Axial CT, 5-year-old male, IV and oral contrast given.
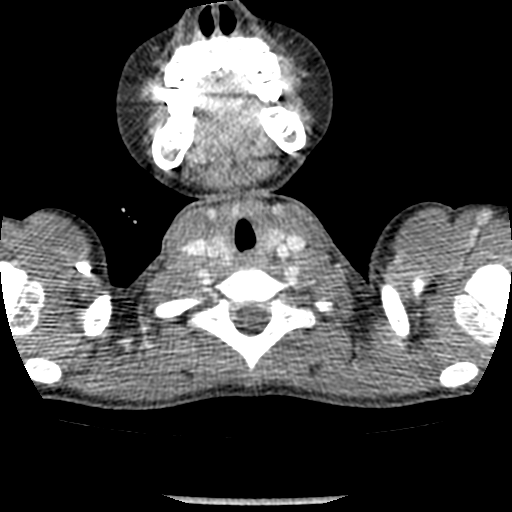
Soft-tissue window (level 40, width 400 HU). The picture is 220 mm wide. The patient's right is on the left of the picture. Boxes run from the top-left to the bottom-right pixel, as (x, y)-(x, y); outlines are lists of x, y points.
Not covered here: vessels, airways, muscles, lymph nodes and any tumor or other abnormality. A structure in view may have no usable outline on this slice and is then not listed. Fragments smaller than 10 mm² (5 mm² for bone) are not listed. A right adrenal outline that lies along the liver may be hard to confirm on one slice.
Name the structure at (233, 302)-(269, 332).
Vertebral canal.
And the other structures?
Esophagus: (233, 249)-(268, 268)
Bone: (1, 261)-(44, 336); (25, 358)-(61, 382); (83, 295)-(110, 335); outline (198, 33) (207, 41) (213, 35) (259, 40) (274, 54) (279, 67) (277, 79) (286, 86) (281, 88) (274, 101) (265, 102) (246, 88) (245, 85) (251, 82) (245, 74) (239, 76) (232, 69) (220, 67) (202, 77) (202, 82) (197, 85) (197, 98) (201, 101) (192, 112) (196, 119) (193, 139) (179, 164) (165, 170) (155, 162) (152, 145) (156, 132) (166, 124) (170, 114) (168, 105) (156, 96) (154, 89) (169, 88) (165, 82) (166, 66) (179, 48) (201, 39); (156, 298)-(197, 317); outline (224, 299) (228, 303) (227, 311) (231, 322) (240, 333) (246, 336) (256, 336) (264, 330) (272, 315) (271, 302) (278, 300) (290, 307) (310, 311) (315, 321) (310, 326) (296, 327) (287, 331) (250, 367) (246, 359) (221, 338) (190, 323) (194, 316) (216, 306) (220, 300); (216, 269)-(286, 303); (260, 106)-(305, 153); (318, 302)-(327, 309); (382, 285)-(408, 336); (440, 362)-(477, 386); outline (488, 264) (500, 264) (508, 271) (509, 275) (505, 312) (502, 318) (497, 318) (500, 322) (500, 329) (496, 339) (488, 344) (481, 342) (460, 325) (453, 309) (455, 297) (462, 294) (468, 295) (465, 290) (466, 283) (479, 268)
Body surface (skin): outline (229, 1) (238, 1) (252, 12) (301, 33) (316, 47) (327, 66) (332, 85) (329, 123) (293, 177) (291, 190) (349, 258) (362, 261) (388, 223) (403, 210) (417, 204) (485, 203) (510, 214) (510, 308) (480, 377) (465, 393) (394, 408) (358, 408) (285, 396) (258, 396) (214, 398) (150, 410) (111, 410) (51, 398) (31, 378) (1, 308) (1, 222) (45, 209) (69, 212) (95, 232) (116, 278) (128, 280) (138, 274) (156, 253) (178, 210) (179, 201) (169, 188) (134, 159) (122, 139) (116, 116) (120, 76) (129, 57) (146, 40) (187, 15) (217, 18)